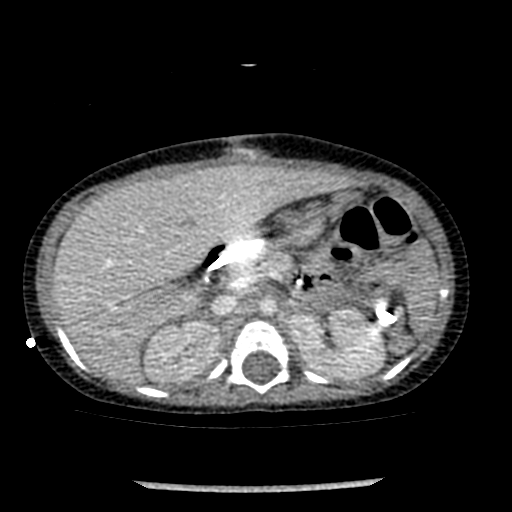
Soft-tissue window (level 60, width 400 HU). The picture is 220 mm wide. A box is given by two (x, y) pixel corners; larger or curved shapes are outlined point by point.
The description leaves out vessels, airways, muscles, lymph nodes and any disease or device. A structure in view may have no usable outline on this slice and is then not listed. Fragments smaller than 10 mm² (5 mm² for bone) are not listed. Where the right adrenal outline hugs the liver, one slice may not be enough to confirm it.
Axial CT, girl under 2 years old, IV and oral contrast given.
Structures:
- Liver: outline (230, 164) (340, 172) (353, 174) (368, 183) (336, 189) (323, 196) (292, 199) (233, 235) (216, 241) (180, 277) (182, 285) (202, 293) (202, 307) (192, 315) (157, 327) (145, 343) (141, 368) (146, 383) (140, 387) (131, 386) (97, 372) (75, 351) (54, 306) (54, 261) (70, 225) (87, 204) (118, 188); area 55.0 cm²
- Right kidney: outline (185, 320) (207, 322) (219, 329) (222, 341) (217, 360) (206, 372) (186, 381) (173, 384) (150, 381) (143, 370) (143, 357) (150, 337) (165, 325); area 7.5 cm²
- Duodenum: outline (223, 240) (228, 240) (230, 260) (233, 268) (228, 276) (219, 284) (204, 289) (183, 283) (182, 277) (213, 245); area 2.8 cm²
- Stomach: outline (310, 198) (323, 200) (327, 212) (327, 226) (316, 240) (307, 245) (270, 253) (249, 269) (238, 271) (234, 268) (230, 249) (232, 236) (291, 201); area 7.5 cm²
- Vertebral canal: (241, 350)-(281, 385)
- Pancreas: outline (282, 251) (289, 252) (295, 257) (295, 268) (288, 271) (283, 271) (268, 266) (250, 273) (244, 273) (254, 268) (268, 256); area 1.1 cm²
- Small bowel: outline (384, 193) (395, 196) (404, 205) (424, 233) (435, 256) (438, 274) (436, 306) (429, 328) (421, 339) (406, 328) (382, 328) (356, 309) (323, 307) (298, 300) (283, 285) (285, 274) (299, 266) (295, 250) (317, 242) (327, 231) (330, 221) (348, 207); area 26.4 cm²
- Left kidney: outline (338, 311) (353, 311) (365, 316) (381, 333) (386, 360) (382, 368) (367, 379) (347, 381) (310, 371) (287, 337) (286, 328) (290, 317) (296, 313) (308, 313) (321, 327) (325, 344) (334, 348) (335, 342) (327, 322) (330, 314); area 9.7 cm²
- Large bowel: (328, 190)-(362, 215); (386, 329)-(415, 357); area 2.2 cm²
- Bone: outline (59, 328) (66, 336) (79, 360) (85, 368) (79, 366) (72, 359) (64, 347) (58, 334); (137, 387)-(167, 397); (209, 359)-(226, 378); outline (255, 321) (262, 321) (273, 326) (282, 339) (282, 343) (287, 351) (285, 367) (288, 375) (287, 379) (272, 385) (262, 393) (247, 384) (228, 381) (228, 378) (232, 374) (231, 354) (236, 346) (238, 336) (247, 324) with a hole (257, 349) (266, 350) (274, 355) (283, 368) (275, 378) (262, 386) (246, 379) (241, 371) (241, 363) (245, 356); (305, 371)-(327, 383); outline (406, 358) (409, 358) (408, 362) (397, 373) (390, 378) (384, 379) (383, 377) (391, 369)
- Body surface (skin): outline (268, 132) (320, 138) (379, 156) (415, 175) (442, 201) (459, 230) (469, 272) (467, 314) (461, 333) (445, 360) (421, 384) (397, 398) (330, 411) (174, 415) (106, 404) (71, 387) (34, 346) (24, 310) (22, 282) (26, 251) (48, 209) (74, 184) (124, 158) (192, 140)